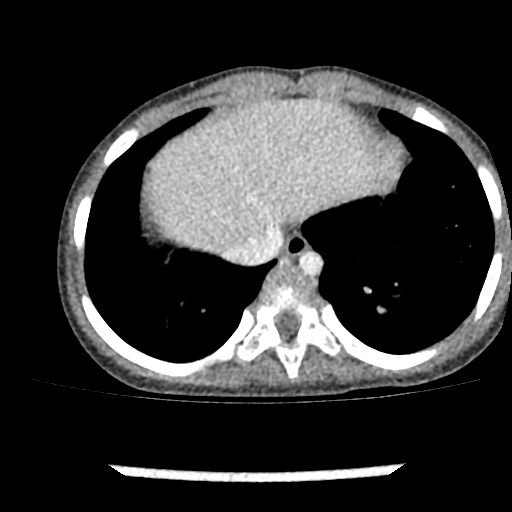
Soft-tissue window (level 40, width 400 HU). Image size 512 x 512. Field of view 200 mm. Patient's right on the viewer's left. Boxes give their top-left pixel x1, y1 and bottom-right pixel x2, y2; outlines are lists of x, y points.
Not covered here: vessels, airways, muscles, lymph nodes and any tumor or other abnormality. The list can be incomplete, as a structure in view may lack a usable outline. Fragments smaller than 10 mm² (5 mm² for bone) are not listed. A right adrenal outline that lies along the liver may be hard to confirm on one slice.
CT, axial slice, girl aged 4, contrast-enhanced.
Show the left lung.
Outline [385, 110, 446, 136, 461, 151, 481, 185, 493, 225, 491, 258, 469, 312, 446, 335, 406, 353, 377, 349, 357, 337, 340, 320, 332, 303, 320, 292, 320, 277, 326, 262, 302, 229, 319, 215, 368, 203, 374, 203, 379, 213, 389, 198, 398, 197, 401, 179, 416, 156, 406, 140, 383, 122, 381, 112] with a hole [382, 301, 388, 303, 391, 318, 375, 311, 375, 305]; 40.6 cm².
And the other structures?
Right lung: outline [196, 111, 204, 113, 167, 137, 145, 159, 137, 188, 137, 237, 157, 267, 164, 270, 185, 272, 196, 265, 200, 270, 211, 265, 224, 270, 255, 270, 267, 264, 270, 267, 263, 274, 255, 296, 243, 307, 237, 326, 216, 349, 196, 359, 171, 361, 131, 345, 101, 315, 86, 282, 86, 231, 94, 197, 108, 169, 139, 140] with a hole [174, 306, 167, 331, 163, 327, 163, 317]; 28.1 cm²
Liver: outline [288, 99, 320, 100, 352, 110, 366, 127, 364, 146, 371, 174, 377, 181, 391, 187, 384, 192, 365, 194, 321, 209, 301, 219, 275, 221, 220, 253, 172, 241, 149, 223, 142, 212, 141, 192, 146, 170, 161, 149, 195, 126, 236, 108]; 38.9 cm²
Spinal canal: x1=276 y1=311 x2=299 y2=334
Esophagus: x1=286 y1=233 x2=306 y2=255
Heart: outline [375, 130, 384, 131, 393, 135, 401, 143, 404, 149, 405, 157, 403, 166, 399, 175, 394, 180, 382, 181, 378, 179, 374, 175, 370, 166, 367, 154, 367, 139, 368, 135]; 2.4 cm²
Bones: x1=74 y1=199 x2=89 y2=244; outline [282, 288, 289, 289, 298, 304, 319, 314, 330, 307, 350, 334, 377, 351, 398, 356, 425, 351, 433, 353, 410, 367, 387, 369, 352, 355, 342, 346, 330, 354, 310, 343, 304, 349, 294, 376, 288, 373, 274, 347, 264, 349, 251, 359, 234, 353, 226, 359, 208, 361, 186, 375, 166, 375, 135, 363, 113, 349, 93, 327, 83, 305, 87, 299, 111, 330, 139, 352, 172, 364, 188, 364, 215, 353, 234, 333, 246, 312, 255, 316, 262, 307, 274, 301] with a hole [292, 303, 296, 305, 302, 322, 297, 345, 288, 349, 280, 345, 273, 319, 280, 309]; x1=105 y1=131 x2=136 y2=162; x1=415 y1=108 x2=443 y2=129; outline [497, 255, 501, 259, 501, 269, 499, 278, 488, 305, 485, 310, 480, 315, 478, 315, 476, 312, 480, 293, 492, 261]; x1=479 y1=168 x2=501 y2=215
Skin surface: outline [244, 66, 339, 66, 363, 72, 431, 100, 461, 121, 478, 138, 510, 206, 507, 212, 511, 229, 511, 282, 507, 299, 510, 307, 491, 341, 470, 362, 440, 379, 406, 387, 317, 397, 195, 397, 153, 393, 126, 385, 105, 371, 86, 351, 66, 316, 57, 267, 62, 217, 80, 170, 105, 137, 147, 101, 204, 76]